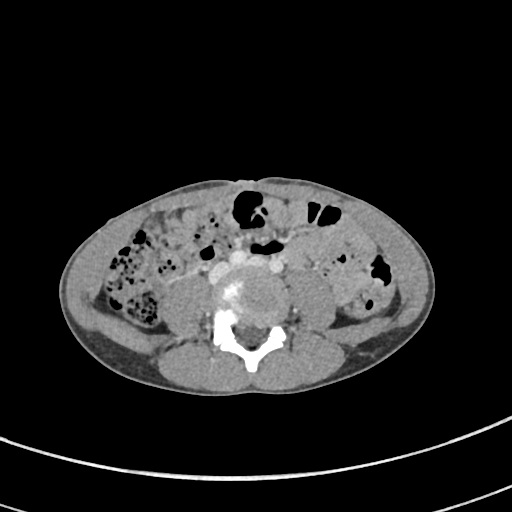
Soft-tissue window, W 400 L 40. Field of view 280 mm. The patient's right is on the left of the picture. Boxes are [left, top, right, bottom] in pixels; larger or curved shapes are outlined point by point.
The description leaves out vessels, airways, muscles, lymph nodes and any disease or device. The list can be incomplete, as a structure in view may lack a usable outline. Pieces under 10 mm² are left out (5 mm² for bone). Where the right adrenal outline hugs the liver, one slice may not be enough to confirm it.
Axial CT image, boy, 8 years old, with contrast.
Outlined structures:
- Small intestine: outline 241,188 252,188 288,200 317,200 342,208 364,229 389,261 396,284 393,298 391,300 381,287 362,285 353,294 349,313 346,314 337,305 329,285 314,269 290,269 277,256 255,255 242,248 234,249 207,270 187,273 183,257 159,240 164,231 164,219 213,202
- Large intestine: outline 148,219 157,220 161,228 158,242 179,255 184,263 183,273 168,286 162,296 160,320 153,327 138,325 114,313 107,307 103,296 103,275 110,256; [351, 287, 389, 319]
- Bones: outline 220,310 229,310 235,315 236,320 231,325 231,331 236,342 244,349 251,352 257,350 268,339 270,332 274,327 279,327 285,335 281,346 264,355 259,360 253,371 248,370 241,356 233,352 223,350 214,342 214,320 217,312; [224, 284, 238, 298]
- Skin surface: outline 264,178 297,178 354,196 390,216 415,239 431,266 435,291 423,324 404,345 356,375 307,391 194,395 146,385 119,375 97,361 80,344 62,312 60,280 74,251 93,232 111,218 188,184 206,180 248,183